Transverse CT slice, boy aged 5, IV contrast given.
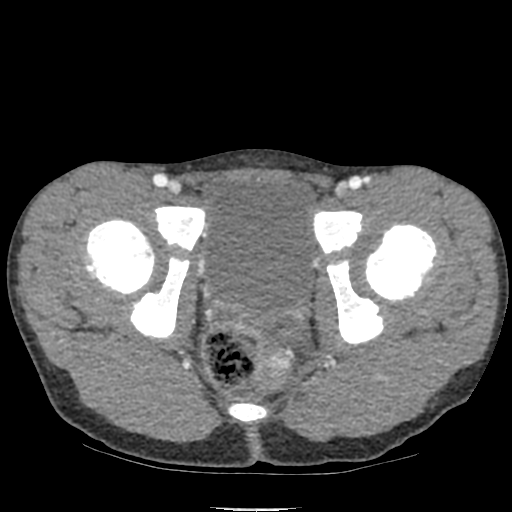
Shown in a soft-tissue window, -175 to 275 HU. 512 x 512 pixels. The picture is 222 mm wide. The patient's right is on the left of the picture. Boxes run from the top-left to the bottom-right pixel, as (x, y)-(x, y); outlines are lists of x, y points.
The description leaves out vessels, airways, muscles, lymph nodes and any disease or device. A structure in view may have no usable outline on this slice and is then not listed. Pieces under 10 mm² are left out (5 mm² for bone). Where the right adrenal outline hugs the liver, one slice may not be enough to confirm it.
Structures:
- Right femoral head: outline (112, 219) (123, 219) (133, 224) (147, 239) (153, 251) (154, 265) (151, 277) (142, 288) (133, 293) (112, 293) (101, 287) (90, 275) (84, 260) (84, 244) (90, 230)
- Rectum: outline (229, 320) (250, 324) (270, 333) (287, 350) (291, 359) (289, 376) (285, 384) (269, 397) (258, 400) (230, 399) (219, 393) (208, 380) (200, 361) (200, 338) (210, 326)
- Urinary bladder: outline (221, 177) (238, 181) (298, 181) (313, 191) (311, 283) (307, 297) (283, 317) (259, 319) (219, 303) (208, 291) (205, 265) (207, 187)
- Large intestine: (270, 316)-(314, 357)
- Left femoral head: outline (395, 224) (411, 224) (427, 232) (436, 247) (438, 257) (429, 284) (416, 295) (404, 300) (381, 297) (371, 289) (365, 276) (366, 260) (382, 234)
- Other bones: outline (172, 257) (180, 261) (187, 260) (189, 262) (178, 296) (175, 326) (167, 337) (159, 338) (145, 335) (135, 327) (130, 319) (133, 306) (148, 292) (158, 293) (160, 291) (169, 269) (169, 260); (155, 206)-(204, 250); (229, 403)-(266, 421); (314, 211)-(361, 253); outline (345, 260) (349, 266) (348, 275) (352, 289) (359, 297) (371, 300) (378, 307) (377, 315) (382, 318) (382, 330) (376, 336) (358, 343) (350, 343) (340, 334) (337, 302) (326, 269) (330, 264) (335, 265)
- Skin surface: outline (244, 149) (279, 150) (349, 166) (423, 167) (471, 191) (485, 205) (497, 226) (510, 260) (507, 299) (510, 303) (481, 375) (459, 404) (420, 433) (379, 457) (310, 467) (257, 465) (214, 468) (159, 463) (127, 455) (84, 434) (57, 412) (20, 335) (4, 282) (4, 265) (16, 224) (28, 203) (43, 187) (66, 172) (93, 162) (177, 162)